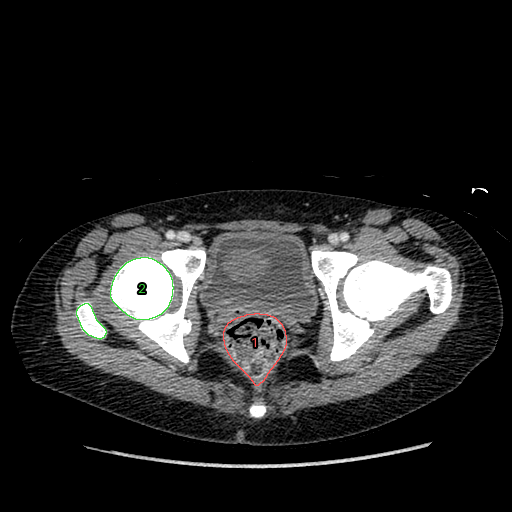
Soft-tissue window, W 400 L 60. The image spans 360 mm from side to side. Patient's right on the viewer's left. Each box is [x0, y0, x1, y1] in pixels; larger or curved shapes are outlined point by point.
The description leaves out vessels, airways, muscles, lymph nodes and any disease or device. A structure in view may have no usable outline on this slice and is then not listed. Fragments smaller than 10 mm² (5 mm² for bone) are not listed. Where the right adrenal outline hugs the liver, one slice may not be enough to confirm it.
Axial CT image, 13 y, girl, with intravenous and oral contrast.
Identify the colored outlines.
1: rectum
2: right femoral head
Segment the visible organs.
[{"structure": "right femoral head", "location": ["outline 84,303 88,303 91,306 96,319 105,328 106,333 104,337 100,339 93,337 88,335 82,329 76,315 76,310 80,305", "outline 140,257 152,258 162,264 172,279 173,289 168,307 161,314 149,319 135,319 127,315 110,297 112,281 118,270 126,262"], "area": "18.6 cm²"},
{"structure": "urinary bladder", "location": ["outline 242,231 285,233 301,240 317,295 316,307 310,314 238,305 209,308 202,305 200,290 214,240 222,234"], "area": "39.9 cm²"},
{"structure": "rectum", "location": ["outline 254,313 275,317 282,324 286,335 286,345 282,354 258,385 255,385 232,360 223,340 223,331 228,322 237,317"], "area": "15.9 cm²"},
{"structure": "left femoral head", "location": ["outline 372,261 386,263 411,273 421,272 428,267 445,269 449,274 451,285 449,304 443,311 433,313 428,291 425,287 419,287 415,288 390,315 382,319 369,320 359,316 350,308 344,297 344,283 353,269"], "area": "21.4 cm²"},
{"structure": "other bones", "location": ["outline 175,249 200,249 205,253 203,270 192,286 183,315 185,320 191,322 191,329 182,336 183,346 188,356 187,362 183,362 168,353 138,328 142,320 155,318 165,311 170,314 175,313 182,303 182,280 161,259 163,252", "[250, 405, 265, 416]", "outline 314,250 348,252 358,258 339,279 335,299 340,312 345,313 351,310 368,322 373,333 355,352 342,360 334,361 330,358 334,339 333,322 331,310 327,308 329,300 325,287 313,271 311,255"]},
{"structure": "skin surface", "location": ["outline 264,189 307,190 393,206 425,208 455,221 482,249 499,287 503,315 489,355 449,393 394,421 340,439 276,447 209,443 170,435 92,407 48,389 33,379 14,338 12,313 31,269 60,237 91,220 151,202 222,190"]}]